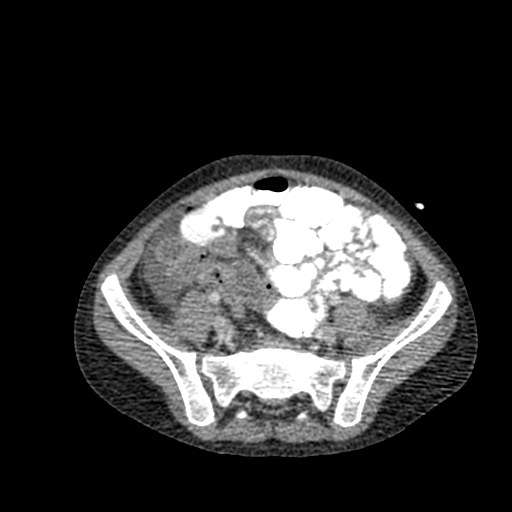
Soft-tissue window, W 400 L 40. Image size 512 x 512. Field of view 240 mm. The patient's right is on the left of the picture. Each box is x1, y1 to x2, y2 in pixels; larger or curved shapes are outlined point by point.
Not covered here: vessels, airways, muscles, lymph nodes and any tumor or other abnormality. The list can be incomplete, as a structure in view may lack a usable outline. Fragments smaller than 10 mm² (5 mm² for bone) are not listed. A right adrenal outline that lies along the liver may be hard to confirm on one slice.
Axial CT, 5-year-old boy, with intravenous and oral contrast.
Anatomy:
- Small bowel: outline [241, 185, 263, 192, 311, 186, 373, 208, 393, 225, 413, 258, 415, 273, 411, 290, 403, 299, 389, 305, 374, 305, 349, 295, 340, 297, 327, 307, 321, 326, 308, 338, 292, 337, 277, 329, 250, 297, 232, 265, 211, 249, 203, 249, 196, 255, 197, 282, 191, 291, 176, 299, 163, 299, 156, 295, 147, 283, 145, 266, 159, 230, 203, 202]
- Large bowel: outline [202, 250, 209, 250, 217, 254, 227, 261, 235, 270, 243, 289, 247, 309, 247, 315, 240, 321, 235, 321, 231, 317, 211, 276, 202, 265, 198, 257]; x1=254 y1=174 x2=289 y2=192
- Bone: outline [112, 274, 117, 277, 135, 313, 155, 335, 174, 349, 195, 353, 196, 372, 211, 403, 213, 421, 206, 425, 198, 425, 189, 420, 181, 392, 169, 366, 148, 343, 133, 334, 116, 317, 101, 289, 106, 278]; outline [261, 348, 309, 352, 319, 358, 343, 362, 345, 373, 331, 383, 331, 397, 326, 407, 319, 408, 307, 391, 282, 398, 264, 398, 247, 389, 240, 389, 223, 405, 216, 397, 214, 382, 202, 371, 203, 359, 206, 356, 253, 352]; x1=298 y1=413 x2=305 y2=419; outline [439, 281, 451, 296, 439, 319, 426, 331, 394, 352, 380, 368, 367, 393, 359, 420, 349, 426, 336, 423, 334, 421, 336, 408, 351, 376, 352, 360, 374, 355, 391, 343, 416, 318]
- Body surface (skin): outline [238, 154, 308, 154, 331, 158, 360, 171, 410, 210, 456, 267, 475, 318, 475, 360, 469, 376, 454, 394, 403, 431, 367, 447, 308, 457, 251, 457, 206, 451, 162, 435, 122, 414, 91, 388, 76, 358, 74, 320, 82, 288, 95, 262, 122, 229, 170, 185, 208, 162]